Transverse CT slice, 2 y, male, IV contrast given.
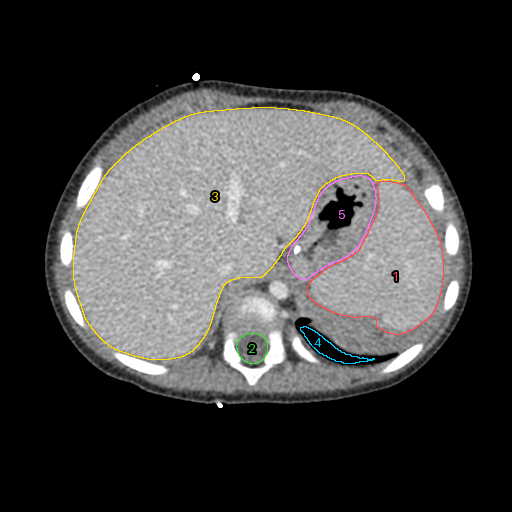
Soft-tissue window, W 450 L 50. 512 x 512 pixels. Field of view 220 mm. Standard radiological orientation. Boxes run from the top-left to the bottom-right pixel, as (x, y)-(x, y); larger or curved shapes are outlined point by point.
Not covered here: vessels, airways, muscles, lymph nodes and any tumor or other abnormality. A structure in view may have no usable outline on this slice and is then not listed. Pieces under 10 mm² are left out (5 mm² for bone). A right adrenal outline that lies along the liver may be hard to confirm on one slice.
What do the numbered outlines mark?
1: spleen
2: spinal canal
3: liver
4: left lung
5: stomach
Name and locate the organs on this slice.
Spinal canal at (236, 333)-(267, 363). The left lung is at outline (303, 326) (306, 326) (314, 330) (336, 348) (346, 354) (357, 356) (360, 358) (363, 357) (368, 359) (374, 359) (355, 363) (343, 363) (340, 361) (335, 361) (319, 353) (309, 343) (304, 334) (300, 330) (300, 327). The liver is at outline (252, 107) (304, 110) (345, 120) (362, 130) (388, 154) (402, 171) (404, 180) (375, 180) (367, 173) (352, 173) (326, 183) (319, 190) (305, 225) (273, 266) (261, 277) (240, 277) (223, 286) (206, 334) (189, 353) (170, 359) (147, 359) (114, 349) (86, 321) (73, 279) (76, 231) (94, 192) (107, 171) (126, 152) (171, 122) (198, 112). Spleen: outline (379, 181) (404, 184) (410, 190) (427, 214) (442, 248) (443, 279) (435, 309) (422, 323) (400, 334) (380, 329) (371, 316) (352, 317) (332, 312) (307, 294) (308, 283) (315, 276) (359, 249) (376, 215). The stomach is at outline (357, 175) (371, 180) (376, 196) (373, 214) (359, 245) (347, 256) (330, 263) (308, 278) (303, 280) (297, 277) (288, 265) (287, 255) (307, 226) (318, 196) (331, 183). The bones are at (60, 232)-(72, 265); (65, 290)-(83, 325); (77, 167)-(101, 207); (115, 353)-(166, 374); outline (272, 332) (279, 333) (281, 344) (283, 347) (283, 358) (280, 362) (274, 363) (265, 371) (257, 379) (255, 383) (250, 384) (244, 374) (235, 367) (233, 367) (224, 358) (224, 347) (228, 335) (234, 334) (233, 346) (240, 358) (239, 363) (244, 367) (255, 369) (261, 368) (266, 364) (264, 359) (270, 349) (269, 335); (240, 298)-(274, 319); (293, 337)-(315, 361); (384, 344)-(421, 372); (424, 185)-(443, 210); (444, 281)-(458, 309); (445, 224)-(458, 254). The skin surface is at outline (196, 79) (272, 88) (333, 90) (363, 96) (402, 118) (435, 153) (453, 185) (467, 223) (472, 256) (471, 282) (455, 327) (440, 348) (411, 375) (383, 389) (334, 400) (209, 404) (159, 395) (117, 379) (93, 365) (72, 343) (54, 311) (45, 276) (46, 239) (60, 196) (78, 163) (112, 122) (165, 90).